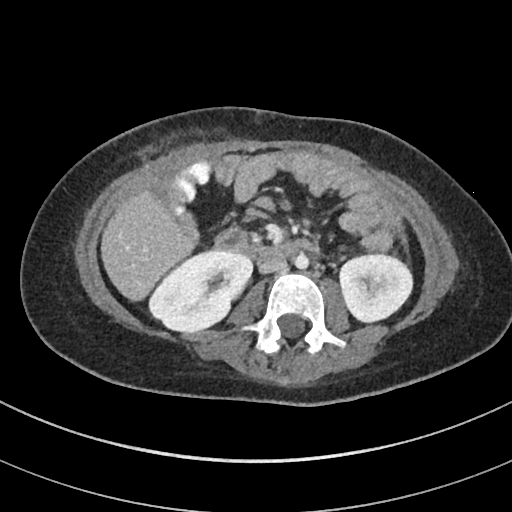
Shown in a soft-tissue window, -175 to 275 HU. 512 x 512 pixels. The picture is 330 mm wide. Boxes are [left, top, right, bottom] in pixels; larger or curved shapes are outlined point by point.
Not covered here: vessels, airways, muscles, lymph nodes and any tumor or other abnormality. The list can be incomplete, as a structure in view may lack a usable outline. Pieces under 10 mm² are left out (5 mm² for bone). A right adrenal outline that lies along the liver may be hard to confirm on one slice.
CT, axial slice, 13 y, boy, with contrast.
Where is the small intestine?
Outline 284,150 304,151 329,158 364,177 373,186 385,219 393,229 390,249 385,253 370,253 359,243 360,236 340,226 338,219 349,211 347,204 350,198 340,197 337,188 329,187 317,197 309,191 307,184 297,181 290,172 279,169 262,181 257,192 242,203 234,201 234,182 223,185 213,170 204,184 196,183 194,198 185,203 185,209 194,216 199,231 195,246 170,208 168,194 175,174 202,160; [253, 196, 275, 212]; [338, 245, 348, 252].
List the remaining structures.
Liver: outline 144,190 149,190 164,205 191,240 193,248 171,266 143,298 134,300 124,295 108,276 102,258 101,240 118,207
Duodenum: outline 231,227 242,229 247,234 250,241 255,244 279,245 301,238 309,241 312,244 313,249 303,249 285,259 271,261 260,261 236,251 216,249 213,246 215,236 220,231
Right kidney: outline 212,251 240,254 251,261 251,274 243,290 231,300 228,312 213,324 195,331 169,328 151,312 148,304 151,295 183,262
Left kidney: outline 372,254 391,256 401,261 411,274 412,285 406,299 392,313 375,321 361,321 351,313 346,304 340,284 340,269 353,258
Bones: outline 292,275 307,278 319,290 323,303 324,326 333,336 342,341 343,345 326,341 318,350 310,352 310,346 305,337 312,327 311,320 298,312 286,312 276,320 279,328 279,337 276,341 277,349 269,353 258,346 259,333 255,329 247,329 246,327 258,323 265,316 274,283 283,276
Skin surface: outline 215,106 243,106 287,115 352,120 385,130 424,153 480,204 510,243 510,329 482,354 438,376 388,393 318,407 184,397 133,389 101,379 52,350 32,327 20,291 20,267 26,238 48,194 80,159 110,138 159,117